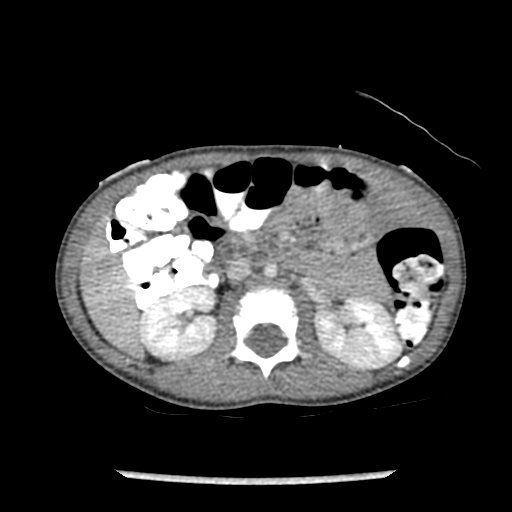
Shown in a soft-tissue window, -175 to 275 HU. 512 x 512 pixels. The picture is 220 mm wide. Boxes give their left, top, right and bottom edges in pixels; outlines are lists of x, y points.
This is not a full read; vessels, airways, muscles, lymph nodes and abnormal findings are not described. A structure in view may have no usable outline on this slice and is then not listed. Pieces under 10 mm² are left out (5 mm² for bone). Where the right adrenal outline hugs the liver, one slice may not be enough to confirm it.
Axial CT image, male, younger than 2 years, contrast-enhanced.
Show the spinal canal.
At left=255, top=326, right=281, bottom=355.
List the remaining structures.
- Liver: outline (110, 212) (103, 225) (102, 234) (107, 251) (121, 258) (123, 271) (135, 285) (133, 304) (141, 313) (138, 336) (143, 354) (140, 359) (121, 351) (104, 337) (92, 320) (82, 295) (80, 265) (86, 241) (96, 222)
- Duodenum: left=218, top=243, right=237, bottom=264
- Small intestine: outline (258, 156) (288, 156) (320, 164) (370, 170) (407, 186) (431, 205) (441, 229) (429, 222) (397, 223) (380, 232) (372, 243) (373, 263) (389, 295) (391, 313) (374, 299) (343, 299) (305, 275) (270, 259) (236, 253) (238, 245) (232, 241) (216, 247) (209, 240) (193, 239) (189, 233) (180, 232) (180, 226) (190, 212) (178, 191) (190, 173) (200, 172) (211, 179) (212, 174) (228, 162)
- Large intestine: outline (204, 167) (217, 168) (210, 177) (201, 171) (189, 172) (176, 192) (188, 211) (178, 232) (188, 234) (194, 241) (213, 245) (219, 265) (219, 283) (215, 288) (193, 284) (176, 289) (159, 296) (141, 310) (134, 302) (137, 284) (124, 270) (122, 256) (108, 249) (105, 224) (117, 203) (153, 174); outline (401, 224) (434, 226) (442, 240) (446, 263) (446, 286) (431, 325) (422, 340) (411, 349) (404, 346) (398, 335) (390, 292) (374, 258) (377, 238)
- Right kidney: outline (194, 286) (209, 288) (216, 294) (215, 305) (210, 311) (193, 311) (195, 318) (207, 315) (215, 320) (216, 332) (211, 345) (204, 351) (175, 361) (155, 356) (146, 349) (140, 338) (140, 321) (144, 311) (163, 296)
- Left kidney: outline (347, 299) (371, 300) (388, 312) (402, 348) (397, 359) (380, 368) (360, 371) (349, 367) (322, 349) (316, 332) (315, 315) (320, 310) (335, 313)
- Skeleton: outline (264, 288) (283, 292) (292, 300) (297, 317) (295, 340) (299, 351) (292, 359) (276, 363) (266, 377) (255, 362) (240, 360) (231, 354) (237, 344) (233, 318) (240, 311) (238, 307) (241, 306) (240, 300) (248, 292) with a hole (260, 322) (277, 324) (289, 339) (286, 346) (269, 358) (256, 355) (242, 341) (251, 327); left=400, top=358, right=407, bottom=365
- Outer skin contour: outline (219, 145) (257, 149) (318, 146) (360, 152) (411, 170) (443, 199) (459, 229) (465, 261) (465, 287) (453, 331) (439, 354) (425, 368) (385, 391) (341, 404) (319, 407) (267, 404) (204, 411) (174, 405) (144, 393) (110, 373) (84, 350) (63, 317) (55, 286) (58, 251) (72, 217) (102, 181) (126, 166) (179, 150)